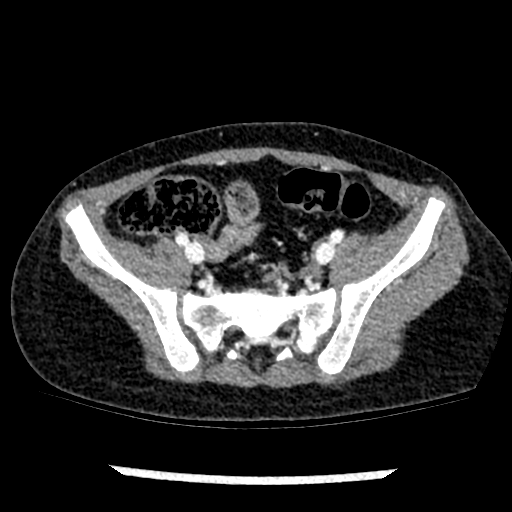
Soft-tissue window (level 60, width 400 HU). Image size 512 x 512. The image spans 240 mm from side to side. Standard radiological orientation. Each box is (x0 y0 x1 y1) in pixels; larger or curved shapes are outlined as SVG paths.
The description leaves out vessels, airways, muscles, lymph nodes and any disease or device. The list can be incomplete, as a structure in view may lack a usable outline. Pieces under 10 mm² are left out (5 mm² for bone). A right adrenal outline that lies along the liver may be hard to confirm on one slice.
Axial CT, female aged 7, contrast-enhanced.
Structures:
[{"structure": "small intestine", "location": ["outline M237 179L246 181L257 194L259 209L255 218L263 222L264 226L247 247L232 252L221 261L211 263L206 260L205 251L198 240L210 236L215 239L228 222L223 194L230 182Z"]},
{"structure": "large intestine", "location": ["outline M170 174L196 175L214 187L220 202V218L211 234L193 236L180 230L162 235H137L120 226L116 210L121 200L142 184Z", "outline M301 165L317 170L336 171L346 179L359 180L369 190L370 211L364 217L354 220L336 211L306 213L298 208L284 205L276 196V177L281 172Z"]},
{"structure": "bones", "location": ["outline M78 206L85 212L105 248L126 271L142 282L167 290L176 297L177 320L198 357L193 368L180 371L171 364L152 317L139 296L127 284L97 266L86 256L66 220L67 214Z", "outline M327 290L336 296L331 324L316 338L311 350L306 352L298 346L300 319L295 313L265 341L254 342L239 326L230 325L223 331L217 346L211 350L205 347L182 315L186 298H210L243 292H258L278 298L311 296Z", "(228 351 236 358)", "(278 349 290 359)", "outline M431 198L440 200L443 209L426 251L375 297L343 367L335 373L325 372L320 367L318 358L340 321L342 288L346 284L372 277L396 255L416 227Z"]},
{"structure": "skin surface", "location": ["outline M265 121L311 122L340 128L427 162L454 182L475 213L510 251V301L491 353L473 385L461 393L434 401L342 417L221 422L172 419L119 409L71 395L43 379L20 349L12 324L10 299L19 256L56 195L86 170L137 146L212 126Z"]}]